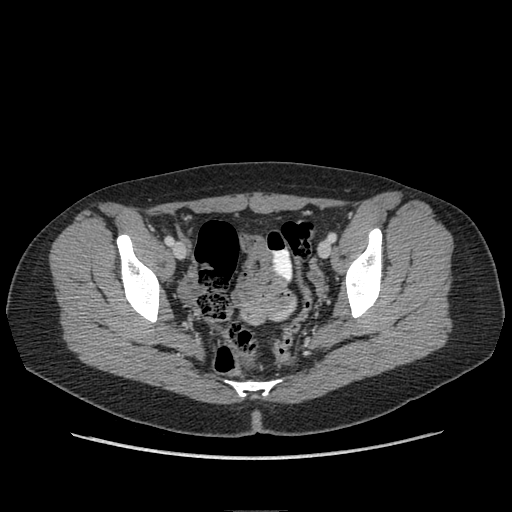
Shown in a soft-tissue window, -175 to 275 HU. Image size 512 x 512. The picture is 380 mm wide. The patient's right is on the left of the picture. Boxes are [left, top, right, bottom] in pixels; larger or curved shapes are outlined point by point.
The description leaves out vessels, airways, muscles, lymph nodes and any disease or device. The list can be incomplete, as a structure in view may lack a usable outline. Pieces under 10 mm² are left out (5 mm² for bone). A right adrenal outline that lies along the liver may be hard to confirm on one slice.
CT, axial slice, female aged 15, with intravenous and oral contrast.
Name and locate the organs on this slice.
| Organ or tissue | Where |
|---|---|
| Large intestine | outline 218,215 229,218 235,224 239,237 240,260 229,282 228,298 236,313 255,334 261,361 257,369 239,376 219,376 212,371 210,330 195,306 199,289 191,262 192,240 202,220; outline 286,220 304,220 312,226 313,242 310,255 305,262 305,271 313,299 311,309 293,341 294,358 289,364 282,365 277,362 273,347 274,343 283,328 299,312 301,306 294,258 280,232 280,226; 51.1 cm² |
| Small intestine | outline 272,229 281,236 291,259 292,276 288,286 295,295 297,306 283,322 269,319 258,325 251,325 244,319 233,299 236,280 247,259 241,247 240,234 245,232 264,237; 25.5 cm² |
| Bones | outline 123,234 129,236 135,256 152,271 157,279 159,285 159,303 157,319 154,322 147,320 139,314 125,296 121,273 121,257 117,245 118,237; outline 225,380 233,382 270,382 274,380 281,381 274,384 269,389 266,395 262,395 265,391 264,389 244,389 242,391 245,395 241,396 236,391 235,388; [345, 228, 381, 318] |
| Skin surface | outline 230,162 296,162 374,174 435,196 461,210 481,233 493,258 501,290 503,318 488,357 432,392 375,419 324,433 289,436 204,437 167,431 103,411 35,375 20,354 7,309 12,277 34,237 64,210 102,188 177,170 |